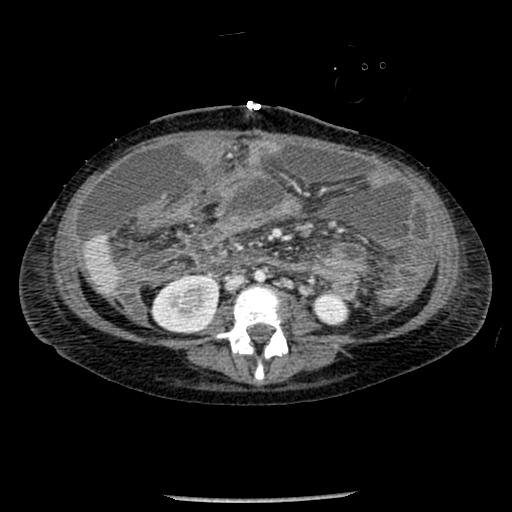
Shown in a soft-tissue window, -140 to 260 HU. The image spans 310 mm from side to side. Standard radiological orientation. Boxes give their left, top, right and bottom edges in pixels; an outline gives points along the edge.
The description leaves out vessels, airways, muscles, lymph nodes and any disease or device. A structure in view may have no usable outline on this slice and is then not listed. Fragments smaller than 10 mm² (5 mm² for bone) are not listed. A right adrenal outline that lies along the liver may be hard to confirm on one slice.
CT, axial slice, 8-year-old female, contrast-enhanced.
Outlined structures:
Liver: left=83, top=235, right=119, bottom=294
Right kidney: outline (185, 275) (209, 276) (217, 282) (219, 287) (213, 319) (205, 328) (190, 333) (166, 329) (152, 317) (152, 304) (158, 293) (168, 283)
Duodenum: outline (247, 250) (261, 250) (263, 251) (263, 253) (257, 259) (250, 262) (245, 262) (233, 268) (227, 268) (222, 265) (223, 261) (226, 259)
Left kidney: left=314, top=293, right=348, bottom=324
Bone: outline (254, 287) (270, 290) (278, 301) (275, 313) (287, 346) (287, 351) (281, 355) (272, 355) (268, 358) (264, 355) (270, 339) (277, 330) (274, 326) (262, 321) (249, 325) (245, 330) (250, 339) (248, 343) (252, 348) (251, 353) (241, 354) (237, 351) (234, 352) (231, 342) (227, 337) (217, 336) (233, 329) (236, 322) (234, 307) (237, 299) (244, 291); left=255, top=364, right=263, bottom=379
Body surface (skin): outline (244, 103) (289, 108) (384, 140) (410, 154) (443, 184) (477, 231) (491, 269) (492, 290) (487, 314) (473, 337) (422, 367) (336, 397) (284, 405) (209, 405) (165, 399) (114, 383) (68, 360) (34, 334) (20, 305) (18, 281) (22, 258) (36, 228) (75, 173) (101, 149) (156, 118) (194, 108)